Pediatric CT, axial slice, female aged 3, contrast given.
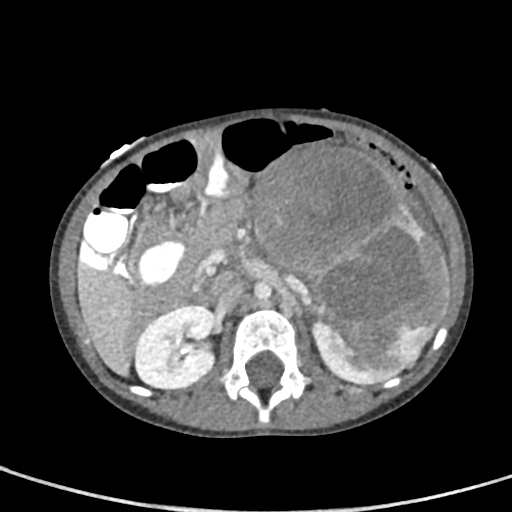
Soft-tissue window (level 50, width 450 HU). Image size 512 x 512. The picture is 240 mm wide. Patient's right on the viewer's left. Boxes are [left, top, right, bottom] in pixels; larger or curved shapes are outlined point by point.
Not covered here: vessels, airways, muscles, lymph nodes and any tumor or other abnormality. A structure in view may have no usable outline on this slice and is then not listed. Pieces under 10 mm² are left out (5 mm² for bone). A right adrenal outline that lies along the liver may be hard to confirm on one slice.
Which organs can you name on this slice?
Spinal canal, liver, duodenum, small intestine, large intestine, right kidney and left kidney.
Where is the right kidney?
Outline 194,305 202,306 213,314 213,327 202,339 183,337 177,352 185,355 197,349 211,350 215,357 213,366 202,377 179,389 161,389 148,385 139,377 135,368 138,339 159,317 178,308; 10.9 cm².
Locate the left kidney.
Outline 316,145 350,148 383,164 397,180 409,210 435,238 445,257 450,293 439,325 416,358 397,375 380,383 352,383 326,367 312,332 312,325 323,312 317,290 303,276 271,262 260,249 253,232 251,202 260,177 294,150; 68.8 cm².
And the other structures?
Spinal canal: outline 262,351 273,352 279,357 283,364 281,376 278,381 267,387 261,387 256,385 249,378 245,368 247,361 253,355
Liver: outline 80,260 92,268 115,276 130,291 127,376 115,372 104,362 90,336 79,299; 9.3 cm²
Duodenum: [194, 278, 216, 307]
Small intestine: outline 217,129 220,130 221,157 249,176 237,241 234,245 212,249 201,259 191,281 192,302 164,312 139,333 132,365 128,355 129,338 133,289 138,282 128,266 131,253 128,249 123,250 109,271 98,269 79,256 82,238 103,256 116,253 128,237 132,217 148,195 153,197 151,212 163,212 170,228 188,235 193,233 208,210 218,202 217,199 194,189 187,202 176,205 171,192 189,181 200,168 200,150 190,137; outline 225,270 229,270 238,275 239,280 235,284 228,287 219,297 216,297 212,292 212,287 217,275; 27.2 cm²
Large intestine: outline 179,138 190,139 197,149 199,165 192,176 163,193 146,194 130,216 125,239 117,250 104,254 92,247 82,232 96,196 123,166; [112, 250, 136, 287]; outline 256,117 316,122 332,128 336,136 331,141 298,145 263,171 253,175 224,158 220,137 226,125; outline 346,131 367,138 381,145 396,156 414,174 416,179 415,187 412,190 404,193 398,178 384,162 362,150 355,149 348,144 345,137; 25.9 cm²
Bones: [131, 386, 150, 395]; outline 262,310 276,312 291,325 294,331 297,369 306,378 301,394 296,398 291,394 281,400 269,410 266,422 260,420 258,408 239,393 235,399 231,398 222,379 233,365 236,332 241,322 246,316 with a hole 262,349 272,350 284,363 284,372 280,380 283,387 272,396 266,410 260,407 257,397 246,387 248,378 244,368 246,361; [384, 378, 399, 387]; [433, 328, 445, 349]
Skin surface: outline 263,109 327,110 366,120 408,144 439,171 461,209 471,242 473,289 467,320 441,370 406,403 362,425 303,437 291,434 200,437 165,429 111,403 84,376 68,352 50,297 48,275 54,237 66,209 82,187 106,161 119,156 135,142 196,120